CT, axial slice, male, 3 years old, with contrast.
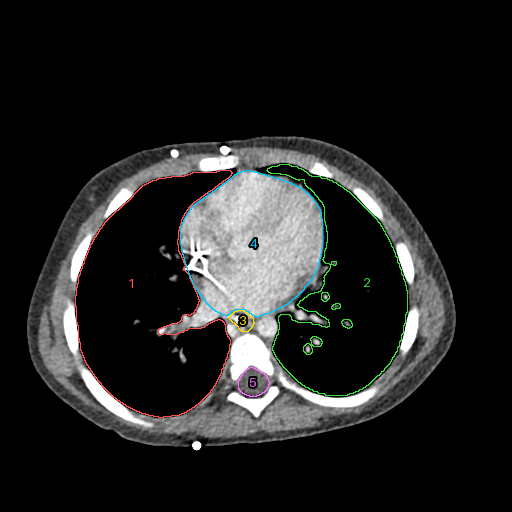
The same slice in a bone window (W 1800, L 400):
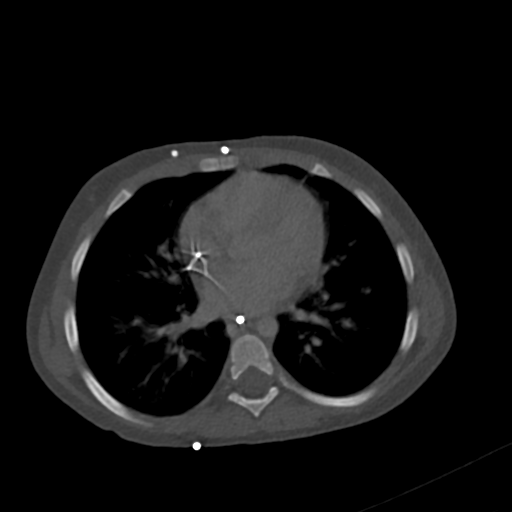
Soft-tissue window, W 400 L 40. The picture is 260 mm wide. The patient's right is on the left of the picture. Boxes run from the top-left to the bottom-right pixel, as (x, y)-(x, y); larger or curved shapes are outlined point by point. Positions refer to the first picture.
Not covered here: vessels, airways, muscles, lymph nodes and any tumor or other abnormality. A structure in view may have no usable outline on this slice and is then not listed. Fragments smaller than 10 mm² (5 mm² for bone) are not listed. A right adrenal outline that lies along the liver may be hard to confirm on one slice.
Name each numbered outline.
1: right lung
2: left lung
3: esophagus
4: heart
5: vertebral canal
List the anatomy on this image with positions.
| Label | Position |
|---|---|
| Vertebral canal | (238, 367)-(269, 396) |
| Right lung | outline (219, 170) (232, 173) (188, 208) (178, 231) (178, 250) (185, 264) (183, 268) (197, 293) (197, 307) (190, 315) (185, 314) (179, 322) (164, 326) (158, 332) (176, 334) (220, 319) (230, 339) (229, 351) (215, 385) (194, 407) (179, 415) (163, 417) (141, 413) (113, 397) (84, 360) (76, 322) (78, 276) (99, 229) (142, 185) (158, 178); area 64.7 cm² |
| Left lung | outline (279, 164) (297, 166) (312, 176) (332, 180) (349, 191) (382, 226) (405, 281) (407, 312) (397, 351) (368, 385) (347, 395) (325, 395) (305, 387) (282, 366) (272, 350) (280, 314) (289, 314) (298, 322) (329, 325) (328, 320) (315, 311) (307, 311) (297, 305) (308, 294) (321, 289) (323, 277) (330, 267) (322, 259) (327, 241) (324, 207) (303, 179) (266, 170); area 45.4 cm² |
| Heart | outline (246, 170) (290, 182) (313, 198) (321, 212) (322, 248) (313, 277) (290, 302) (256, 317) (244, 309) (236, 309) (226, 316) (212, 309) (195, 288) (182, 254) (180, 227) (195, 203) (234, 174); area 41.5 cm² |
| Esophagus | (228, 310)-(254, 331); area 1.0 cm² |
| Bone | (63, 305)-(77, 353); outline (88, 235) (90, 235) (89, 244) (77, 275) (73, 280) (70, 274) (72, 258) (79, 245); outline (83, 369) (88, 371) (101, 387) (125, 408) (134, 418) (146, 424) (149, 424) (146, 425) (143, 423) (130, 421) (109, 410) (95, 397) (87, 386) (82, 376); (105, 189)-(131, 216); (200, 156)-(236, 170); outline (273, 386) (277, 388) (277, 394) (259, 412) (257, 416) (254, 415) (246, 407) (228, 399) (228, 396) (232, 393) (236, 393) (246, 399) (260, 399) (264, 397) (269, 389); (230, 334)-(273, 379); outline (281, 375) (290, 385) (324, 397) (345, 398) (355, 396) (374, 388) (375, 391) (365, 401) (354, 406) (326, 406) (316, 403) (306, 398) (294, 389) (284, 385) (280, 379); (311, 163)-(331, 176); (354, 188)-(381, 217); outline (399, 244) (403, 244) (406, 247) (412, 261) (414, 272) (413, 278) (410, 282) (404, 274) (398, 256) (396, 247); outline (414, 309) (418, 314) (417, 329) (411, 345) (406, 351) (404, 351) (401, 348) (401, 345) (406, 328) (406, 322) (409, 313) |
| Body surface (skin) | outline (261, 136) (306, 137) (343, 148) (374, 168) (402, 197) (431, 241) (451, 289) (455, 327) (445, 355) (409, 396) (388, 411) (361, 423) (304, 437) (204, 447) (164, 446) (132, 441) (93, 423) (64, 402) (44, 382) (28, 347) (30, 301) (67, 210) (92, 177) (137, 152) (170, 144) |